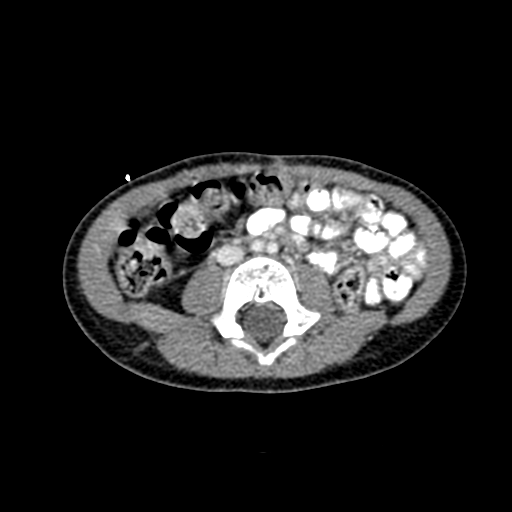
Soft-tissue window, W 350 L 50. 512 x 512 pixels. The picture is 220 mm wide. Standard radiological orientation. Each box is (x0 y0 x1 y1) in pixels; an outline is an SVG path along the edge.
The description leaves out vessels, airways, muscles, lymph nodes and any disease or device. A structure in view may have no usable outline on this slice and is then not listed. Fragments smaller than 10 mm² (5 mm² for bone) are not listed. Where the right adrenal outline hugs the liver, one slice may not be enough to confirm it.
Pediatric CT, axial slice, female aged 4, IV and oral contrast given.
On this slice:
- Small intestine: outline M304 182H315L326 188L342 185L358 193L372 194L382 202L385 213L388 210L400 212L407 226L418 230L427 248V266L421 280L411 285L402 300L369 305L364 298L368 272L363 266L350 264L329 273L311 264L290 243L272 237H251L242 231L241 225L250 214L265 208H287L295 191Z
- Large intestine: outline M256 170L281 171L295 178V186L284 205L260 206L245 214L187 273L155 283L136 297H129L122 291L114 274L112 257L123 228L183 186Z; (332 267 365 311)
- Bones: outline M257 257L271 258L288 268L299 304L306 310L319 314L317 320L302 333L292 335L295 342L281 351L269 364L261 363L258 354L265 357L291 337L283 334L288 320L285 310L278 303L273 300L261 304L247 301L236 310L234 320L243 333L239 339L252 350L237 346L233 343L232 337H224L214 322L223 311L229 277L241 263Z
- Skin surface: outline M217 152L317 154L348 158L396 175L425 192L453 223L466 261L463 293L444 328L420 351L390 369L353 381L283 393L210 392L179 388L139 376L111 360L79 327L64 294L63 263L74 230L97 202L125 182L185 158Z